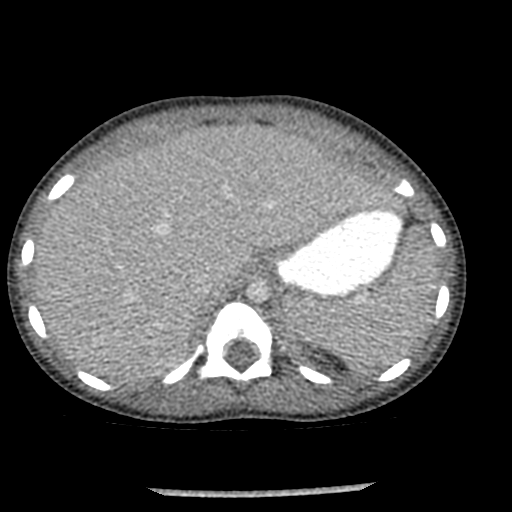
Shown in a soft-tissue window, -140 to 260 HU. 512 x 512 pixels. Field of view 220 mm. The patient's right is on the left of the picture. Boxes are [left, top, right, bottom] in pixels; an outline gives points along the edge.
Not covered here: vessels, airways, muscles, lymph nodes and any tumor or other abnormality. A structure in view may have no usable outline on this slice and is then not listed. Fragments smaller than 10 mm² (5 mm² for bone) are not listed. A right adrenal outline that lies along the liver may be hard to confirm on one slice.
Pediatric CT, axial slice, 3-year-old girl, IV and oral contrast given.
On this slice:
The liver is at outline 238,124 280,128 308,139 338,164 369,178 398,198 406,213 383,205 351,209 298,241 254,251 236,277 203,299 197,310 187,356 163,375 127,382 111,381 74,364 59,348 46,326 35,287 38,240 53,207 90,171 107,160 193,129. Spinal canal: outline 238,338 244,338 251,341 257,348 257,356 255,360 250,365 243,368 238,368 232,365 224,357 224,349 226,344. Stomach at outline 372,207 395,210 403,216 404,222 388,271 363,291 344,297 305,293 282,283 258,262 257,256 261,251 295,244 347,212. Spleen at outline 412,223 421,224 429,230 437,252 439,271 429,316 411,348 384,367 363,372 354,369 331,349 318,347 301,337 282,308 283,295 292,291 303,296 343,299 371,292 391,275 402,251 406,231. Bones at [21, 239, 34, 265]; [28, 306, 46, 337]; [48, 174, 73, 199]; [78, 371, 110, 390]; outline 199,345 203,347 203,350 195,357 187,372 177,381 172,383 164,382 163,380 165,377 171,371 188,360 196,352; outline 233,302 250,307 270,329 271,344 268,363 271,371 267,376 258,376 247,380 223,375 201,377 200,370 208,360 207,335 219,312 227,304 with a hole 237,336 254,342 260,352 260,358 241,373 232,368 222,357 224,344; [299, 366, 330, 383]; [379, 359, 409, 380]; [395, 180, 413, 196]; [431, 223, 445, 246]; [435, 286, 449, 317]. Skin surface: outline 256,94 310,98 360,118 403,150 438,190 457,225 466,269 463,309 446,352 421,382 395,400 366,413 328,421 247,419 202,424 161,423 118,415 71,394 38,365 26,348 16,327 6,290 4,268 12,235 31,192 71,146 103,122 126,110 178,96.